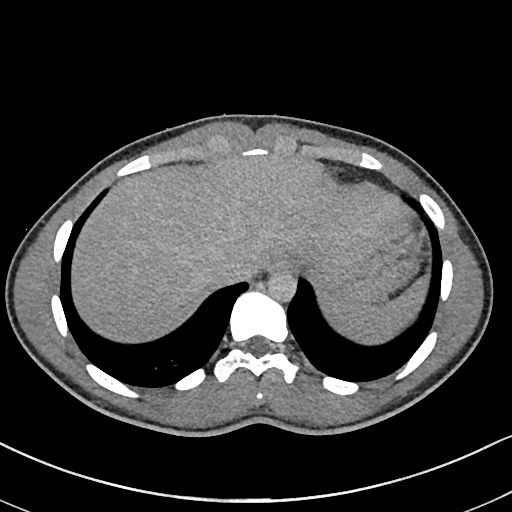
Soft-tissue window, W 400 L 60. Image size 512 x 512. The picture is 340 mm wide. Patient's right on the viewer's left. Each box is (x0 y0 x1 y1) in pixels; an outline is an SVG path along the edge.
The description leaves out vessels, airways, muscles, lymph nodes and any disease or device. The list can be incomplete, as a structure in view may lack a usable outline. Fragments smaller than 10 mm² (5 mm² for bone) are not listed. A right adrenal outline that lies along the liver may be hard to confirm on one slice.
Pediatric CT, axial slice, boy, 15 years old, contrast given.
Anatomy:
[{"structure": "right lung", "location": ["outline M96 200L73 244L69 293L79 318L97 336L125 346L154 342L187 322L215 292L228 287L231 289L229 320L214 351L200 367L172 383L148 387L117 379L86 356L68 326L60 298L62 258L75 224Z"]},
{"structure": "liver", "location": ["outline M258 156L313 160L340 184L368 182L393 194L408 206V216L383 243L336 268L319 269L278 257L253 276L213 290L180 324L154 339L124 343L102 337L91 329L74 305L72 259L83 225L114 185L124 178L163 166L213 164Z"]},
{"structure": "spinal canal", "location": ["outline M255 336L263 338L267 343V350L261 355H256L248 349V343Z"]},
{"structure": "esophagus", "location": ["outline M280 259L286 260L293 265V272L291 274H271L265 270L267 267Z"]},
{"structure": "left lung", "location": ["outline M427 223L437 235L441 277L435 312L423 340L396 369L374 379L350 381L319 369L296 340L288 322V307L300 282L305 281L311 288L317 312L334 334L364 348L387 344L419 320L430 295L434 248Z", "(409 201 419 210)"]},
{"structure": "stomach", "location": ["outline M407 223L417 234L420 261L416 273L399 289L380 301L360 303L342 299L316 287L314 277L317 272L338 270L361 260L387 243Z"]},
{"structure": "spleen", "location": ["outline M427 274L429 275L427 292L415 320L395 336L378 345L361 344L340 333L329 323L319 304V297L326 294L352 304L381 306L397 298L414 282Z"]},
{"structure": "skeleton", "location": ["outline M55 295L59 299L65 318V335H62L59 331L53 316L51 308V299Z", "outline M68 220L71 222V229L61 256L56 261L53 253L55 237L61 226Z", "outline M89 364L114 378L137 395L135 397L125 396L102 386L89 374L86 367Z", "outline M142 156L148 157V161L150 164L148 168L124 175H118V172L124 166Z", "outline M199 369L203 371L204 377L196 386L185 390H180L176 387V384L179 381Z", "outline M234 349H238L245 354L249 353L256 359L266 354L271 355L282 353L291 364L297 366V369L289 383L284 379V372L279 368L269 367L256 375L250 369L243 366L237 367L224 381H220L214 372L216 365L221 359L226 357Z", "outline M248 292H259L281 306L284 311L287 330V335L282 341L277 342L260 334L240 341L233 338L230 327L232 311L238 298Z", "(243 149 267 155)", "outline M326 377H331L345 382L354 383L357 386V389L350 394L342 395L334 393L324 387L323 380Z", "outline M363 153L370 155L377 160L381 164V166L379 168H370L360 165Z", "outline M433 332L436 334V340L431 351L422 362L408 374L403 377L397 378V376L405 368L415 352L426 338Z", "outline M423 194L430 197L441 210L444 218V225L442 228L436 225L421 204L420 196Z", "outline M446 260L452 266V284L447 297L443 299L441 296L442 267Z"]},
{"structure": "outer skin contour", "location": ["outline M224 114L290 116L347 128L382 140L421 166L448 194L469 223L485 252L491 272L493 299L489 319L467 358L440 385L413 405L372 425L331 435H307L263 423L205 437L173 435L115 419L86 405L46 373L18 340L8 318L4 285L18 246L38 219L88 170L119 148L173 126Z"]}]